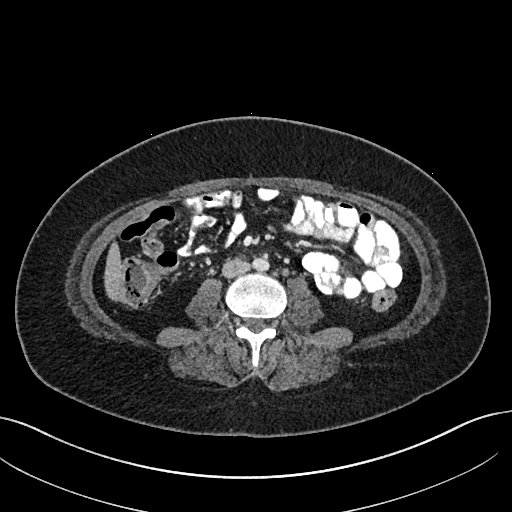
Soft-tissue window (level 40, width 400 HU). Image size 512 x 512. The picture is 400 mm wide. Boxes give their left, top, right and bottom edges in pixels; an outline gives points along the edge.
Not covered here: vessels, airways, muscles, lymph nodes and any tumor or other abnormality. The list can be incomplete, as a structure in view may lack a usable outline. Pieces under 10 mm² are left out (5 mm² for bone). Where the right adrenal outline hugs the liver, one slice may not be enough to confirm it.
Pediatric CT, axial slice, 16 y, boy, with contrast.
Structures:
[{"structure": "liver", "location": ["left=104, top=242, right=120, bottom=299"]},
{"structure": "small intestine", "location": ["outline (221, 188) (241, 190) (239, 208) (246, 225) (225, 248) (223, 246) (234, 220) (232, 207) (230, 205) (220, 208) (204, 207) (202, 211) (213, 216) (216, 221) (210, 227) (204, 224) (198, 227) (191, 249) (194, 250) (203, 244) (208, 248) (217, 248) (216, 253) (180, 256) (177, 268) (170, 274) (162, 274) (155, 261) (142, 251) (139, 238) (124, 242) (118, 237) (127, 224) (143, 218) (156, 206) (169, 204) (176, 209) (176, 219) (155, 234) (163, 243) (165, 250) (176, 250) (186, 243) (192, 225) (189, 211) (180, 206) (180, 202) (187, 196)", "left=256, top=187, right=279, bottom=201", "outline (302, 194) (326, 204) (346, 200) (353, 203) (360, 213) (368, 211) (378, 220) (386, 221) (399, 244) (396, 262) (402, 272) (400, 282) (394, 287) (386, 284) (371, 292) (362, 289) (353, 298) (322, 293) (313, 274) (302, 265) (301, 260) (307, 253) (315, 251) (334, 256) (340, 262) (338, 272) (343, 277) (358, 279) (369, 267) (353, 248) (355, 231) (349, 241) (342, 243) (284, 229) (283, 223) (289, 222) (294, 212) (293, 197)"]},
{"structure": "large intestine", "location": ["left=117, top=257, right=159, bottom=309", "left=372, top=289, right=396, bottom=312"]},
{"structure": "bones", "location": ["left=226, top=274, right=285, bottom=317", "outline (241, 327) (245, 327) (255, 334) (258, 334) (266, 328) (273, 328) (275, 330) (275, 335) (272, 338) (266, 338) (260, 344) (257, 365) (254, 365) (252, 363) (252, 346) (250, 342) (246, 338) (239, 337) (235, 332) (238, 328)"]},
{"structure": "skin surface", "location": ["outline (236, 116) (305, 122) (368, 140) (423, 170) (455, 201) (481, 251) (491, 307) (483, 344) (473, 362) (454, 381) (398, 411) (358, 425) (311, 435) (261, 439) (238, 434) (187, 435) (138, 425) (73, 401) (36, 376) (20, 344) (14, 300) (26, 249) (52, 205) (87, 172) (140, 142) (188, 124)"]}]